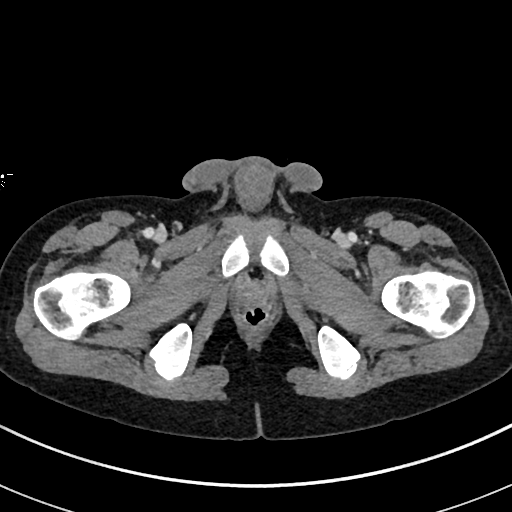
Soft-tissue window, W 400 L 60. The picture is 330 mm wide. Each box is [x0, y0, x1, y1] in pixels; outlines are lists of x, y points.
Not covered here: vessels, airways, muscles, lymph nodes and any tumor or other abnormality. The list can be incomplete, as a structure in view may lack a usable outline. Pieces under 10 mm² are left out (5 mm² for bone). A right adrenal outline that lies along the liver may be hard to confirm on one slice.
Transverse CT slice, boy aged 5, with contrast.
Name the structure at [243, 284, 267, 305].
Prostate.
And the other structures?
Right proximal femur: outline 71,273 117,276 127,283 130,298 124,307 89,323 78,338 68,340 56,335 42,323 34,309 34,296 39,287
Gonads (testes): [186, 159, 230, 183]; [285, 163, 321, 189]
Rectum: [244, 307, 266, 331]
Left proximal femur: outline 422,272 440,272 466,280 472,286 474,306 471,314 459,329 445,337 433,336 426,329 392,313 382,302 383,288 390,280
Other bones: [150, 323, 192, 380]; [222, 236, 248, 276]; [260, 236, 288, 275]; [318, 326, 359, 379]
Outer skin contour: outline 252,156 278,164 306,164 318,170 323,177 323,184 319,186 321,193 330,199 356,196 416,198 437,204 469,224 487,243 510,284 510,373 469,395 414,417 352,435 288,443 265,439 210,442 146,433 62,405 1,375 1,260 37,220 64,204 86,198 128,194 173,197 181,192 187,173 197,164 211,159